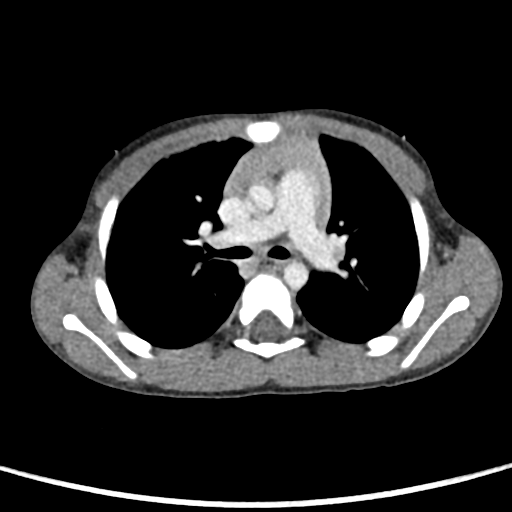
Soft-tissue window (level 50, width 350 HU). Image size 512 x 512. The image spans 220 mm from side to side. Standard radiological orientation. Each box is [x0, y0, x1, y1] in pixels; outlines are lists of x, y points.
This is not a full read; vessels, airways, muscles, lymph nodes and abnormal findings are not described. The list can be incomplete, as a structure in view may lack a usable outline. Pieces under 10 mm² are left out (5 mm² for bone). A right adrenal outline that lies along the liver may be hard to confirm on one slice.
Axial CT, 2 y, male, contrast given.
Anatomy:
[{"structure": "spinal canal", "location": ["[252, 314, 280, 342]"]},
{"structure": "right lung", "location": ["outline 233,138 243,140 249,147 237,159 223,184 215,210 219,225 215,227 213,220 203,219 197,227 196,236 181,241 187,246 199,247 202,252 193,265 192,275 208,262 222,260 234,265 243,285 227,316 209,335 183,347 156,345 141,337 124,321 110,291 107,256 118,210 158,163 204,144 218,144"]},
{"structure": "left lung", "location": ["outline 323,137 362,150 381,167 405,201 417,244 417,274 409,300 389,327 363,341 348,341 323,331 309,320 298,302 299,293 314,275 335,275 344,281 353,275 367,292 370,290 356,269 358,258 351,254 354,247 349,241 359,228 347,230 344,219 337,221 340,231 328,228 334,204 334,179 322,148"]},
{"structure": "thymus", "location": ["outline 287,135 312,137 325,162 331,197 327,223 322,232 316,228 319,202 317,190 308,174 296,167 271,179 253,183 242,196 225,197 223,194 231,173 248,151 259,144"]},
{"structure": "esophagus", "location": ["[257, 258, 282, 274]"]},
{"structure": "bones", "location": ["outline 68,314 74,315 87,329 99,338 121,362 135,374 135,376 131,378 125,374 119,366 89,336 77,330 67,329 63,324 63,318", "[95, 279, 116, 323]", "[99, 199, 117, 256]", "[118, 332, 151, 357]", "outline 293,338 298,338 303,342 297,347 281,351 270,356 264,356 252,351 245,350 237,346 234,342 236,340 245,339 254,345 261,343 283,344", "[239, 274, 293, 327]", "[247, 122, 279, 142]", "[368, 336, 397, 355]", "outline 458,296 465,296 468,299 469,303 467,307 463,310 459,310 449,315 434,330 412,362 409,365 403,367 403,361 440,317 448,305", "[403, 294, 423, 327]", "outline 413,202 417,202 420,206 427,226 428,253 423,269 421,267 419,239 412,212"]},
{"structure": "skin surface", "location": ["outline 293,108 326,108 367,118 396,132 419,152 447,209 483,241 500,271 499,304 475,344 443,369 403,384 352,391 234,398 182,398 129,392 96,382 60,359 46,345 34,325 32,288 42,263 76,222 92,181 105,161 139,134 180,118"]}]